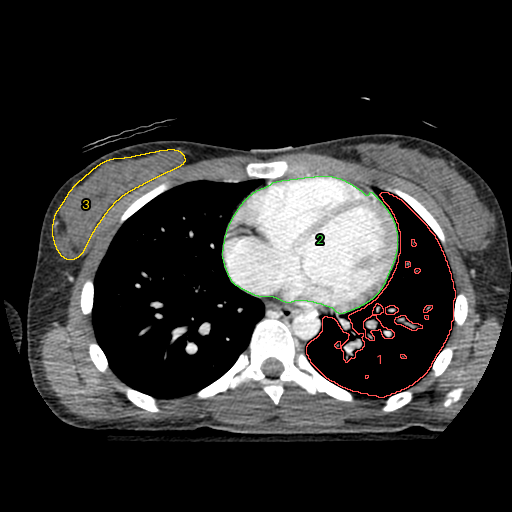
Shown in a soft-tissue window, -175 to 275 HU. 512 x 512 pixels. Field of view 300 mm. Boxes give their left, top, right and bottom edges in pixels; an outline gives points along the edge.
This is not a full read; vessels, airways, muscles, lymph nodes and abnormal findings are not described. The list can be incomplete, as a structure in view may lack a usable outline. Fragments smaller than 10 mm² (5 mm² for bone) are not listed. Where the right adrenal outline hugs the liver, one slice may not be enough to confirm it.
CT, axial slice, female aged 13, with intravenous contrast.
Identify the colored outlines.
1: left lung
2: heart
3: right breast
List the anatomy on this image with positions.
| Organ or tissue | Where |
|---|---|
| Right breast | outline (167, 149) (180, 151) (185, 158) (183, 164) (123, 195) (104, 215) (78, 257) (66, 259) (61, 256) (54, 244) (52, 224) (56, 211) (72, 187) (106, 160) |
| Right lung | outline (250, 180) (257, 180) (259, 184) (232, 208) (224, 224) (219, 252) (230, 283) (263, 305) (263, 314) (253, 324) (247, 345) (226, 371) (190, 393) (158, 397) (132, 387) (110, 366) (94, 329) (94, 282) (114, 237) (129, 218) (173, 188) (190, 182) (238, 184) with a hole (155, 299) (165, 305) (159, 310) (164, 315) (161, 320) (153, 317) (155, 311) (147, 304) with a hole (202, 321) (212, 324) (208, 336) (202, 337) (196, 332) with a hole (149, 323) (153, 327) (138, 337) (137, 333) with a hole (185, 324) (190, 326) (188, 338) (198, 344) (198, 352) (188, 356) (183, 351) (185, 338) (182, 337) (168, 348) (164, 361) (169, 331) |
| Heart | outline (314, 176) (340, 178) (366, 195) (372, 192) (390, 213) (397, 231) (395, 258) (382, 288) (366, 303) (343, 313) (312, 301) (285, 302) (272, 296) (254, 295) (231, 281) (222, 258) (228, 225) (249, 195) (272, 182) |
| Vertebral canal | left=261, top=357, right=284, bottom=377 |
| Esophagus | left=279, top=306, right=294, bottom=320 |
| Left lung | outline (381, 192) (401, 199) (435, 235) (455, 290) (451, 329) (431, 366) (412, 385) (384, 397) (338, 385) (326, 378) (306, 354) (307, 344) (322, 330) (324, 316) (334, 318) (349, 334) (341, 346) (346, 362) (364, 345) (363, 334) (352, 328) (348, 315) (378, 296) (392, 276) (400, 252) (398, 224) (379, 195) with a hole (377, 303) (383, 311) (373, 314) (373, 308) with a hole (390, 305) (398, 309) (393, 314) (385, 312) with a hole (372, 315) (394, 333) (391, 338) (385, 338) (379, 329) (370, 331) (373, 340) (365, 336) (363, 322) with a hole (401, 315) (422, 327) (412, 330) (397, 324) (394, 320) |
| Left breast | outline (365, 142) (422, 147) (451, 162) (491, 210) (495, 226) (491, 244) (483, 251) (470, 251) (455, 233) (444, 210) (426, 191) (409, 179) (371, 167) (361, 160) (357, 146) |
| Bone | left=80, top=282, right=93, bottom=313; left=89, top=344, right=107, bottom=371; outline (161, 185) (165, 186) (165, 188) (162, 191) (147, 201) (125, 219) (123, 220) (121, 218) (124, 212) (137, 199); outline (129, 389) (145, 394) (152, 398) (157, 411) (152, 412) (136, 405) (128, 397) (127, 391); outline (272, 318) (288, 326) (294, 340) (293, 364) (301, 372) (311, 376) (310, 372) (298, 364) (298, 358) (302, 355) (318, 374) (345, 390) (351, 396) (350, 400) (340, 400) (324, 391) (316, 390) (311, 393) (293, 380) (283, 381) (280, 376) (284, 366) (275, 357) (266, 358) (260, 366) (266, 382) (247, 378) (234, 387) (229, 386) (212, 396) (199, 395) (203, 389) (223, 376) (241, 355) (246, 356) (247, 361) (250, 362) (250, 345) (256, 327) (264, 320); left=247, top=161, right=287, bottom=178; left=264, top=385, right=283, bottom=403; outline (402, 392) (410, 393) (411, 397) (409, 401) (394, 410) (386, 411) (384, 408) (387, 405) (388, 400) (392, 396); outline (396, 190) (412, 197) (426, 209) (440, 227) (444, 236) (443, 240) (438, 236) (426, 221) (395, 191); outline (448, 348) (452, 352) (450, 361) (446, 368) (439, 375) (436, 375) (433, 368) (434, 362) (440, 353); left=449, top=388, right=461, bottom=401; left=454, top=295, right=468, bottom=324 |
| Body surface (skin) | outline (364, 134) (401, 134) (442, 146) (487, 183) (503, 215) (511, 257) (510, 289) (503, 322) (475, 388) (445, 427) (82, 428) (57, 417) (34, 384) (26, 351) (12, 334) (7, 310) (9, 307) (20, 312) (26, 309) (44, 215) (53, 196) (71, 176) (109, 152) (143, 142) (185, 140) (240, 150) (280, 149) |